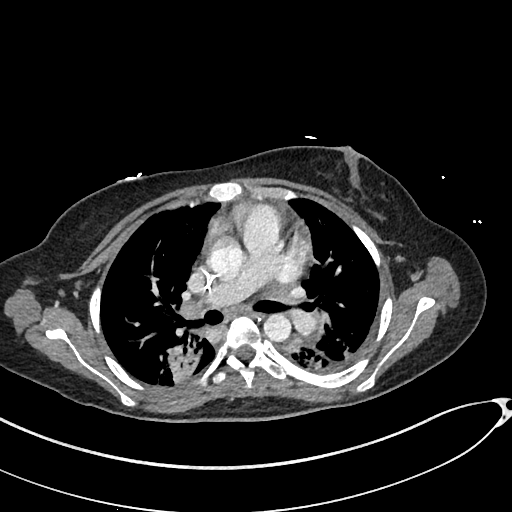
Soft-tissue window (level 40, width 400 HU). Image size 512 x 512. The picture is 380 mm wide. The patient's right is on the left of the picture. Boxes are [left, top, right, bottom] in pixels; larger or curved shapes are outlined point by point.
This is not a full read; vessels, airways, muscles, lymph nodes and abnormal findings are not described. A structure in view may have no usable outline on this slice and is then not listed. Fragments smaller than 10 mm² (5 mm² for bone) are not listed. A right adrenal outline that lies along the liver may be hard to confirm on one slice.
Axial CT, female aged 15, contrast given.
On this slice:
| Label | Position |
|---|---|
| Right lung | outline 208,202 216,204 217,208 207,223 201,248 180,294 181,301 171,307 187,321 202,320 210,310 216,310 222,318 218,323 177,327 175,335 179,342 165,351 172,383 148,383 119,362 106,340 100,318 104,282 122,247 151,216 with a hole 151,275 158,278 158,297 151,291; [198, 340, 214, 368]; area 70.3 cm² |
| Heart | outline 244,199 276,200 287,204 309,233 311,263 302,282 285,297 263,295 237,305 212,307 190,291 188,279 200,259 212,218 225,202; area 56.7 cm² |
| Vertebral canal | [236, 345, 254, 361] |
| Esophagus | [248, 312, 265, 325] |
| Left lung | outline 302,198 319,204 346,224 371,257 379,280 375,314 367,333 354,350 347,345 336,359 318,346 327,330 333,329 330,314 316,304 316,298 310,297 303,287 316,264 324,268 334,259 330,254 322,263 314,256 310,228 291,205 293,200 with a hole 340,264 342,271 334,276 335,269; area 41.2 cm² |
| Left breast | outline 335,148 352,150 366,161 395,196 401,216 398,224 381,226 374,223 326,185 316,170 315,162 322,153; area 20.7 cm² |
| Bone | outline 58,328 62,329 65,332 69,342 74,347 80,357 90,367 99,372 113,384 115,384 122,391 122,393 133,402 132,405 125,404 122,401 119,393 107,380 94,373 81,363 77,358 74,350 65,340 61,338 51,339 45,334 46,331 49,329 53,330; [90, 289, 100, 331]; outline 106,357 111,358 116,362 128,377 142,388 134,388 124,383 110,369 106,361; outline 241,317 248,318 256,326 259,333 256,333 253,330 248,330 244,334 248,342 242,343 235,348 228,345 225,349 225,353 220,357 221,359 216,367 203,381 202,378 204,374 215,360 219,350 227,340 227,332 230,329 232,322 235,319; [210, 183, 241, 200]; [213, 372, 224, 383]; [227, 355, 243, 369]; [240, 370, 253, 387]; outline 258,340 262,344 267,340 279,354 292,364 316,375 338,373 362,360 367,360 367,362 362,371 347,383 331,388 322,387 298,379 288,373 285,374 285,377 279,378 274,377 261,366 255,365 250,367 249,364 256,355 256,350 251,344; [285, 192, 294, 199]; outline 354,227 361,230 374,245 379,256 378,264 375,262 372,255 354,230; outline 422,297 431,298 434,301 433,305 417,315 408,336 386,358 374,375 373,384 370,387 359,390 358,387 372,375 380,361 405,335 414,320 417,304; outline 388,299 391,300 392,304 391,316 385,332 378,339 377,338 380,327 381,312 385,302 |
| Body surface (skin) | outline 304,144 347,147 362,154 399,182 426,216 456,234 473,252 485,281 483,311 471,334 440,363 400,387 356,405 337,406 271,421 193,423 144,421 114,415 76,403 0,366 0,263 38,244 59,217 76,202 132,176 207,168 268,150 |